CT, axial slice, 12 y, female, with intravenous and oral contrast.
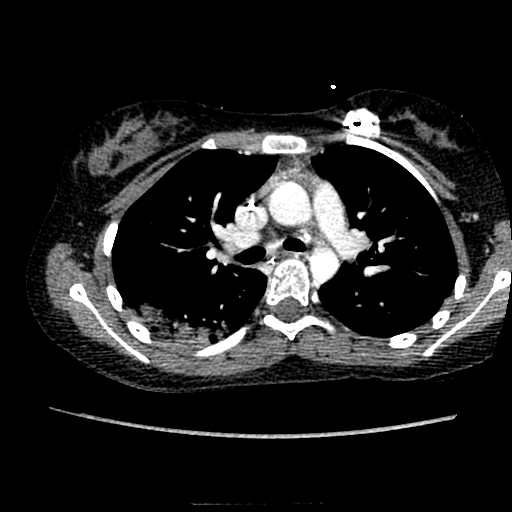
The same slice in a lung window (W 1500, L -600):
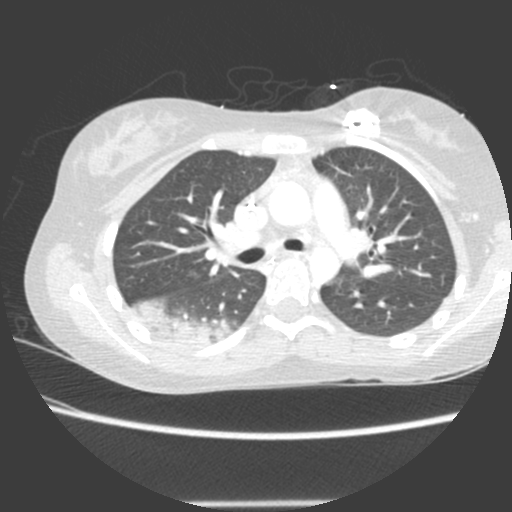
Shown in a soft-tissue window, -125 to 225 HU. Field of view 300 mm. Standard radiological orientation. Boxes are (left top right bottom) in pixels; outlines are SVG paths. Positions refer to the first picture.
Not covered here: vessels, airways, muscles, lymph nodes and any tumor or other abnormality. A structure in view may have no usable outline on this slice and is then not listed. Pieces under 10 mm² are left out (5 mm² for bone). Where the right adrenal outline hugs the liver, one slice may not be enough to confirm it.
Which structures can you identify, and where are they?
Right breast: outline M151 100H184L201 104L216 109L219 120L207 133L141 169L101 205L84 207L64 201L59 191L60 176L66 155L76 138L106 114Z. Right lung at outline M199 150H230L241 156H263L275 161L268 177L236 205L233 218L225 223L217 219L218 209L222 207V191L219 189L215 193L209 216L201 225L204 228L207 225L212 236H206L203 243L190 247H179L165 241L154 243L177 254L204 249L205 258L213 261L209 269L211 276L220 266H237L256 270L265 277L263 293L245 320L235 327L224 318L208 320L202 317L197 320L184 311L171 316L165 311L164 303L157 299L129 305L114 275V242L126 213L181 160Z with a hole M183 213L195 216L198 221L191 224L181 216Z; (237 248 263 263). The esophagus is at (265 252 285 269). Spinal canal at (276 298 301 320). Left lung at (284 239 303 250); outline M344 146L373 150L406 170L436 205L453 247L455 278L451 290L423 322L393 335L356 331L340 320L320 297V289L332 281L343 265L358 268L364 278L390 271L392 267L383 262L361 267L359 256L372 252L369 259L373 260L386 251L388 244L407 238L398 234L399 225L388 235L374 240L364 227L352 224L340 192L312 164L318 155Z with a hole M368 186L372 206L368 216L358 220L355 213L367 203L365 189Z with a hole M419 265L430 275L414 274L411 271Z. The left breast is at outline M375 89L422 96L441 104L469 124L482 141L496 171L499 188L495 198L487 205L475 204L447 175L399 140L378 134L338 132L322 122V112L351 96Z. Skeleton at outline M76 283L80 284L83 287L87 298L99 314V316L105 322V324L131 348L144 356L148 360L146 362L127 350L105 329L96 315L85 304L75 300L69 294L70 288Z; (103 223 117 254); (107 286 121 310); outline M132 321L142 325L148 331V337L150 340L148 342L139 340L130 331L128 324Z; outline M241 329H244V333L238 342L234 345L214 354H199L202 350L207 347L212 346L228 338Z; (203 139 215 147); (262 136 305 153); outline M267 315H272L278 321L285 324L295 323L306 316H311L321 321L326 326H330L332 328L329 329L326 326L313 323L300 329L294 335L293 338L290 339L282 331L275 329L264 322L263 319Z; (267 260 309 305); outline M348 134H351L357 138L380 144L399 154L422 176L432 190L435 197L409 170L399 162L386 154L376 149L368 147L366 145L350 143L347 137Z; (390 333 415 347); outline M499 271H507L509 273L508 285L504 288H500L495 291L463 326L441 341L430 355H424V352L443 335L475 311L476 308L490 292L494 278Z; (433 311 449 328); (455 276 465 298). Outer skin contour: outline M376 88L412 92L450 108L481 137L495 167L510 211V302L503 314L495 344L480 365L412 383L349 378L304 385L162 393L132 387L89 369L42 330L26 292L28 259L54 197L64 157L76 137L97 118L134 102L164 99L188 100L238 112H307Z.